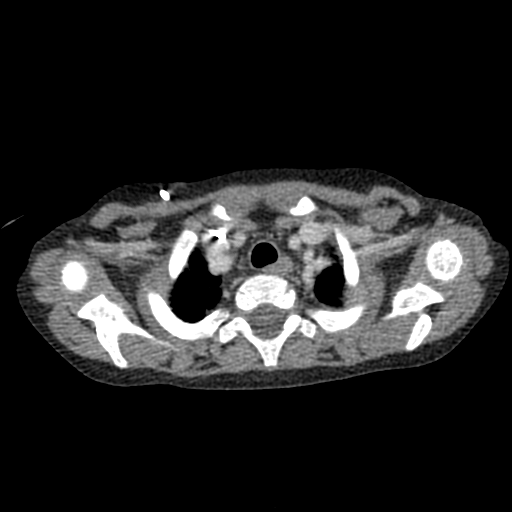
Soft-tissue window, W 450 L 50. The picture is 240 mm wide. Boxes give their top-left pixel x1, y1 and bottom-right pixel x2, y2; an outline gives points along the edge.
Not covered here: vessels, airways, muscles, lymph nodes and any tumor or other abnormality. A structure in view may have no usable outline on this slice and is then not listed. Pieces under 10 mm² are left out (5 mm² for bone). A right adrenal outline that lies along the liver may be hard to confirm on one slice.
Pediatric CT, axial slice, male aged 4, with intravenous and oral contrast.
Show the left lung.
At x1=316 y1=267 x2=342 y2=301.
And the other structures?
Right lung: x1=173 y1=256 x2=219 y2=321
Spinal canal: x1=249 y1=305 x2=284 y2=335
Esophagus: x1=274 y1=256 x2=292 y2=272
Bones: x1=62 y1=261 x2=87 y2=290; outline [100, 294, 103, 294, 110, 302, 116, 304, 132, 324, 152, 337, 127, 332, 121, 332, 117, 336, 119, 352, 126, 362, 125, 366, 117, 365, 100, 343, 96, 335, 94, 322, 91, 319, 78, 315, 79, 310, 86, 303]; outline [151, 292, 158, 294, 166, 303, 170, 311, 179, 320, 188, 324, 196, 324, 216, 310, 228, 315, 211, 335, 204, 335, 195, 339, 183, 339, 170, 333, 156, 319, 152, 313, 148, 300, 148, 294]; outline [186, 230, 193, 232, 197, 238, 187, 255, 185, 263, 177, 275, 173, 278, 170, 275, 168, 268, 169, 261, 175, 245, 184, 231]; x1=213 y1=205 x2=230 y2=220; outline [293, 314, 313, 324, 315, 326, 315, 332, 311, 337, 305, 335, 300, 330, 302, 326, 300, 323, 281, 345, 276, 357, 275, 365, 266, 365, 259, 350, 240, 330, 236, 330, 236, 334, 224, 342, 220, 341, 219, 339, 220, 329, 234, 318, 241, 317, 249, 325, 251, 333, 255, 337, 262, 341, 272, 340, 282, 332, 286, 320]; x1=236 y1=275 x2=294 y2=310; x1=290 y1=197 x2=314 y2=215; x1=312 y1=306 x2=363 y2=331; outline [336, 229, 347, 240, 350, 249, 355, 253, 355, 259, 359, 272, 358, 280, 354, 285, 350, 284, 346, 279, 344, 272, 343, 254, 340, 250, 336, 237]; outline [418, 282, 428, 286, 439, 293, 443, 299, 441, 301, 429, 303, 418, 311, 410, 311, 406, 314, 399, 314, 393, 317, 388, 317, 387, 316, 393, 310, 393, 301, 397, 293, 400, 290, 413, 287]; outline [421, 314, 425, 314, 430, 318, 431, 327, 423, 339, 415, 347, 412, 349, 408, 349, 406, 348, 406, 345, 410, 338, 413, 327]; x1=426 y1=240 x2=462 y2=280
Skin surface: outline [332, 167, 359, 167, 382, 172, 423, 194, 461, 206, 476, 215, 510, 249, 509, 280, 469, 333, 438, 359, 414, 367, 273, 389, 206, 390, 167, 385, 111, 385, 90, 378, 66, 361, 32, 325, 20, 304, 18, 281, 37, 242, 118, 187, 137, 182, 197, 180, 255, 168]